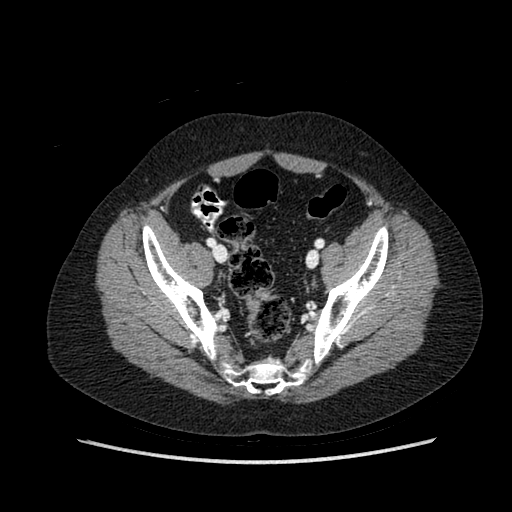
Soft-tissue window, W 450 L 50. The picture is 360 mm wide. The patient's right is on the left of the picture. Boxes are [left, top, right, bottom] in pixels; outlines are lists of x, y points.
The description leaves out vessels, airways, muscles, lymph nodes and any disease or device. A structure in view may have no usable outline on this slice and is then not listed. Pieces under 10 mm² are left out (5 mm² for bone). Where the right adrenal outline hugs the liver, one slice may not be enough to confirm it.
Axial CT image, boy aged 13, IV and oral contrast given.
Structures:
| Label | Position |
|---|---|
| Small bowel | outline 200,183 211,187 219,198 225,203 223,211 215,219 213,223 211,233 208,232 203,224 190,211 190,199 192,194 198,188 198,184 |
| Large bowel | outline 234,214 244,216 255,223 256,233 252,241 259,246 274,272 272,293 261,296 251,311 249,311 247,302 228,285 227,278 231,270 228,254 234,246 218,237 215,232 216,224 221,219; [231, 166, 280, 210]; [306, 183, 349, 219] |
| Rectum | [251, 296, 290, 341] |
| Bone | outline 146,226 153,232 171,268 201,291 204,304 215,323 212,336 214,351 212,357 152,277 142,238; outline 267,358 278,360 285,365 289,372 296,372 307,360 311,362 311,369 299,384 286,386 276,393 272,393 270,391 277,385 276,382 253,382 251,384 256,390 253,393 243,385 235,385 225,379 222,375 226,370 243,369 254,362 265,360; outline 381,228 387,232 387,254 381,275 357,304 327,352 316,361 314,359 314,333 329,292 349,279 359,269 368,255 376,233 |
| Body surface (skin) | outline 296,111 329,114 367,133 404,167 459,231 477,270 483,296 479,335 462,368 442,387 399,413 359,429 311,437 257,435 227,438 173,431 115,411 63,380 52,367 47,353 48,304 66,256 100,202 159,140 191,120 228,112 272,116 |